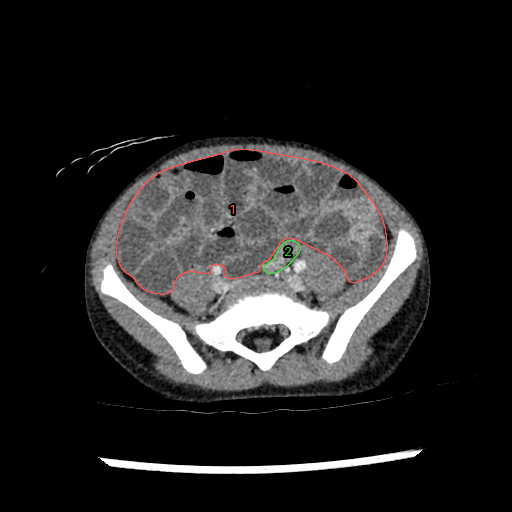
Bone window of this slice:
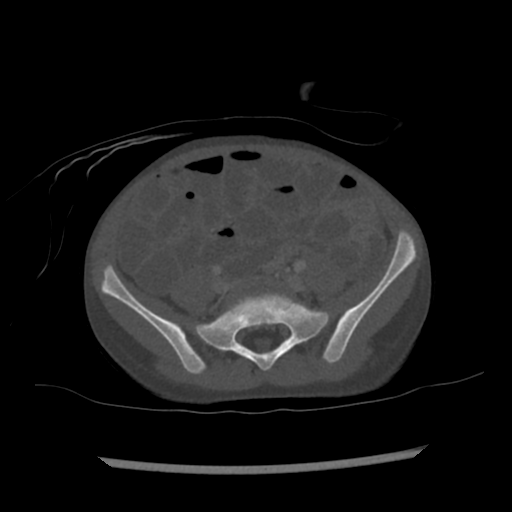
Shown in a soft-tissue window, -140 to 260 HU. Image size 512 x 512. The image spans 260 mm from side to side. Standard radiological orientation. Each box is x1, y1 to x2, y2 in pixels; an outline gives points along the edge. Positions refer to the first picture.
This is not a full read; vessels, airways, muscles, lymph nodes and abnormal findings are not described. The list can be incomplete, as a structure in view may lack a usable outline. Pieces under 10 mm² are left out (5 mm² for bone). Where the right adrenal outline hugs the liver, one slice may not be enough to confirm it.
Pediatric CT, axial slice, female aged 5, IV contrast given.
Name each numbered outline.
1: small intestine
2: large intestine
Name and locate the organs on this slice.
The small intestine is at outline [233, 149, 260, 150, 314, 160, 348, 173, 369, 196, 383, 220, 387, 249, 381, 267, 362, 280, 350, 282, 329, 255, 296, 239, 286, 238, 258, 272, 231, 279, 226, 277, 221, 265, 214, 264, 209, 273, 188, 271, 181, 274, 168, 293, 143, 289, 121, 268, 116, 255, 118, 232, 130, 202, 140, 188, 162, 170]. Large intestine at outline [287, 240, 294, 240, 297, 242, 300, 246, 299, 252, 293, 260, 283, 269, 274, 273, 267, 273, 263, 269, 264, 265, 275, 256, 280, 245]. The bones are at outline [108, 265, 113, 268, 126, 289, 142, 305, 155, 314, 172, 321, 181, 328, 188, 343, 205, 364, 205, 368, 201, 372, 189, 372, 183, 366, 168, 341, 148, 321, 123, 302, 102, 292, 103, 270]; outline [263, 294, 284, 295, 310, 310, 326, 312, 328, 320, 314, 336, 294, 345, 266, 370, 231, 350, 218, 349, 196, 332, 197, 325, 212, 322, 240, 299] with a hole [263, 323, 283, 323, 290, 329, 291, 334, 275, 349, 260, 354, 236, 341, 235, 335, 240, 329]; outline [401, 230, 407, 232, 412, 237, 416, 250, 415, 258, 364, 314, 353, 331, 341, 357, 329, 363, 323, 358, 323, 354, 338, 320, 348, 308, 360, 302, 378, 284, 390, 263, 398, 234]. Skin surface: outline [220, 137, 270, 137, 323, 149, 378, 183, 417, 224, 429, 262, 427, 311, 406, 357, 377, 387, 343, 397, 181, 403, 157, 395, 140, 384, 114, 360, 96, 337, 86, 309, 84, 271, 88, 245, 100, 218, 117, 195, 161, 156, 189, 142].